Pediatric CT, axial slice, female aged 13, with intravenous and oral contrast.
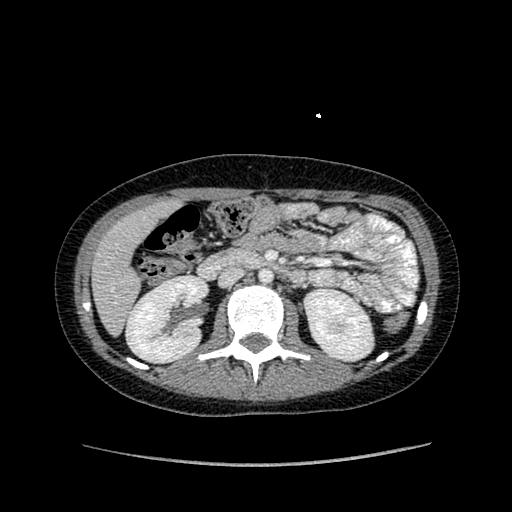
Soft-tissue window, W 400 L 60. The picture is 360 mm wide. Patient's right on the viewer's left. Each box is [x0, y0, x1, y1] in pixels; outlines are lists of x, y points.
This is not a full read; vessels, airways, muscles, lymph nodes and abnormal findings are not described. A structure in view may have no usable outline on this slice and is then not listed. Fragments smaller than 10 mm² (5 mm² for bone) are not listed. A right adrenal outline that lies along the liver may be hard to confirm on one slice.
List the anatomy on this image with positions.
- Liver: outline 168,198 179,200 181,205 161,218 131,253 129,264 139,277 140,284 120,332 113,336 105,327 93,298 91,270 94,255 104,235 118,221 144,206
- Right kidney: outline 184,275 203,280 208,286 207,294 199,303 172,309 170,319 175,324 188,324 199,328 199,342 173,361 146,361 136,355 126,341 126,325 130,313 137,302 152,289 171,278
- Large intestine: outline 186,204 194,204 201,210 201,219 194,232 194,237 201,246 201,259 185,272 150,285 139,274 137,260 143,255 157,257 163,252 149,251 142,246 142,242 160,222; outline 263,192 268,194 273,202 270,205 254,212 249,218 245,231 232,238 226,237 221,232 214,217 206,210 207,205 213,201 234,199 249,194 256,196; [382, 311, 411, 334]
- Duodenum: outline 226,248 238,248 257,254 272,264 287,270 303,270 305,277 300,281 292,282 283,274 268,267 262,266 252,268 235,264 227,265 221,269 217,276 212,280 205,279 196,273 198,266 205,259
- Small intestine: outline 296,202 314,203 321,209 342,206 366,214 374,213 397,224 415,248 419,280 413,306 405,305 399,311 381,313 344,289 310,284 308,272 316,269 340,269 351,276 373,270 371,263 349,252 257,250 232,243 248,230 257,213 276,204
- Spinal canal: [243, 333, 267, 350]
- Left kidney: outline 318,288 341,291 364,309 369,317 373,333 373,347 367,355 356,361 342,361 329,356 314,340 310,333 303,299 307,293
- Skeleton: [127, 358, 147, 369]; outline 250,286 269,288 281,299 283,317 276,339 280,346 285,350 309,356 309,359 305,360 293,356 287,356 284,359 276,355 262,361 258,365 258,377 255,380 251,364 236,358 233,354 203,360 198,357 200,354 225,348 233,341 234,331 228,319 228,303 235,292 with a hole 250,332 261,332 273,341 255,354 238,342 242,336; [376, 352, 387, 361]; [417, 302, 427, 323]
- Outer skin contour: outline 218,154 302,156 367,168 405,183 436,212 455,247 459,297 455,319 443,348 415,382 388,398 344,411 203,417 166,411 135,401 107,385 84,364 64,334 54,295 56,261 71,225 92,202 127,180 163,166